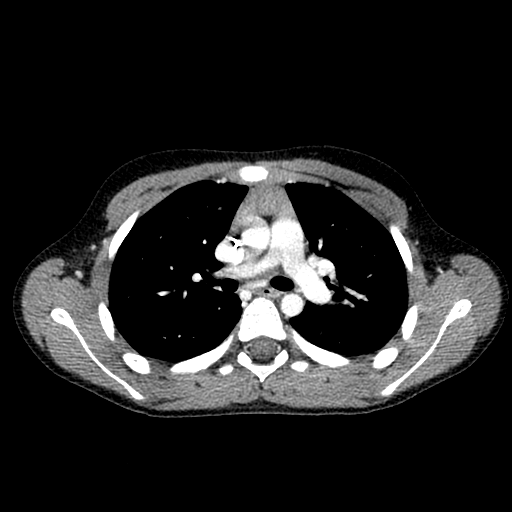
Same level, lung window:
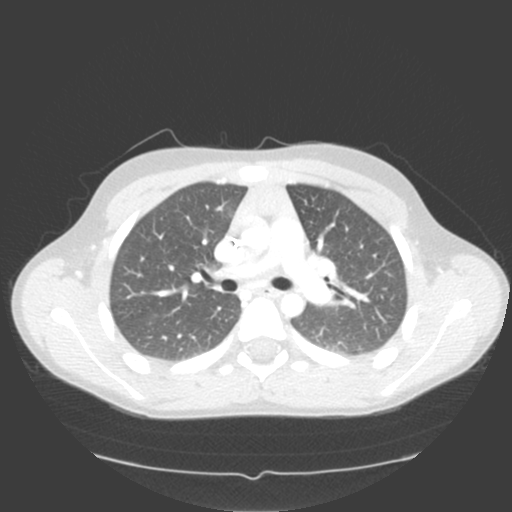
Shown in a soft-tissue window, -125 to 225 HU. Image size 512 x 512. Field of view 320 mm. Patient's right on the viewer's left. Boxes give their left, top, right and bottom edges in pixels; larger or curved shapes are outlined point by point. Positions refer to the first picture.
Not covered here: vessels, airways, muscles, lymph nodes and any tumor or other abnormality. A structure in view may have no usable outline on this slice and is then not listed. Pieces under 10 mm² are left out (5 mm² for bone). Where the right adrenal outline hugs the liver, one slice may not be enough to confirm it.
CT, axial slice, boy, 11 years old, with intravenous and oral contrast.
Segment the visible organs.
Spinal canal: left=251, top=338, right=276, bottom=360
Right lung: outline (198, 182) (235, 184) (246, 188) (227, 230) (213, 248) (215, 263) (203, 267) (214, 282) (210, 286) (213, 290) (223, 292) (219, 283) (223, 280) (232, 280) (237, 285) (232, 293) (239, 299) (239, 316) (229, 332) (209, 349) (179, 359) (148, 355) (128, 341) (112, 315) (110, 280) (114, 262) (122, 243) (143, 216) (175, 192) with a hole (194, 271) (203, 274) (209, 283) (192, 282) (190, 276) with a hole (183, 285) (188, 288) (184, 300) (180, 289) with a hole (172, 287) (177, 291) (168, 296) (160, 297) (153, 293)
Left lung: outline (290, 184) (309, 184) (342, 194) (377, 222) (393, 241) (405, 274) (405, 311) (393, 334) (375, 349) (349, 353) (336, 344) (315, 343) (292, 324) (291, 320) (299, 316) (308, 303) (320, 308) (355, 308) (356, 305) (347, 297) (336, 297) (337, 288) (358, 301) (370, 300) (365, 293) (342, 281) (334, 262) (321, 254) (324, 245) (322, 234) (317, 238) (315, 249) (310, 246) (286, 188)
Thymus: outline (268, 184) (279, 186) (285, 191) (293, 208) (293, 215) (289, 217) (281, 214) (254, 214) (248, 217) (240, 225) (237, 232) (231, 234) (228, 230) (249, 191) (256, 186)
Esophagus: left=257, top=286, right=278, bottom=299
Bones: outline (55, 308) (61, 308) (69, 314) (78, 332) (94, 357) (112, 374) (124, 381) (136, 391) (141, 396) (140, 398) (134, 397) (121, 383) (104, 371) (86, 351) (78, 337) (70, 328) (54, 320) (51, 316) (51, 312); outline (102, 303) (108, 310) (111, 317) (113, 325) (113, 339) (110, 339) (107, 336) (99, 318) (98, 309) (100, 304); outline (136, 212) (137, 215) (130, 229) (114, 253) (110, 256) (109, 246) (113, 237) (121, 225) (132, 214); left=123, top=353, right=149, bottom=373; outline (230, 337) (231, 340) (224, 352) (215, 361) (205, 368) (195, 372) (172, 371) (171, 369) (176, 364) (214, 350); left=220, top=366, right=232, bottom=374; left=238, top=298, right=285, bottom=340; outline (283, 350) (285, 350) (287, 353) (287, 359) (281, 365) (269, 373) (262, 381) (260, 381) (259, 377) (256, 374) (238, 361) (238, 355) (241, 352) (243, 352) (250, 359) (250, 362) (253, 365) (269, 366) (274, 363) (276, 356); left=240, top=166, right=267, bottom=181; left=292, top=362, right=307, bottom=371; outline (293, 332) (295, 332) (306, 342) (323, 350) (341, 356) (347, 360) (347, 363) (337, 366) (329, 366) (313, 359) (303, 351) (297, 344) (293, 337); left=373, top=348, right=397, bottom=368; outline (461, 299) (466, 299) (471, 304) (466, 314) (450, 322) (446, 326) (430, 354) (390, 393) (383, 394) (383, 390) (412, 368) (429, 350) (436, 340) (440, 328) (450, 310) (454, 304); outline (392, 227) (396, 227) (398, 229) (407, 244) (411, 255) (411, 270) (407, 267) (404, 262) (394, 240) (391, 232); left=402, top=306, right=417, bottom=339
Skin surface: outline (312, 144) (355, 150) (391, 167) (408, 182) (441, 227) (481, 251) (502, 272) (509, 284) (510, 296) (501, 324) (485, 350) (464, 370) (402, 403) (368, 413) (156, 417) (116, 405) (67, 381) (50, 370) (28, 346) (14, 318) (13, 296) (19, 277) (36, 256) (78, 222) (104, 181) (126, 162) (144, 154) (178, 148) (272, 150)